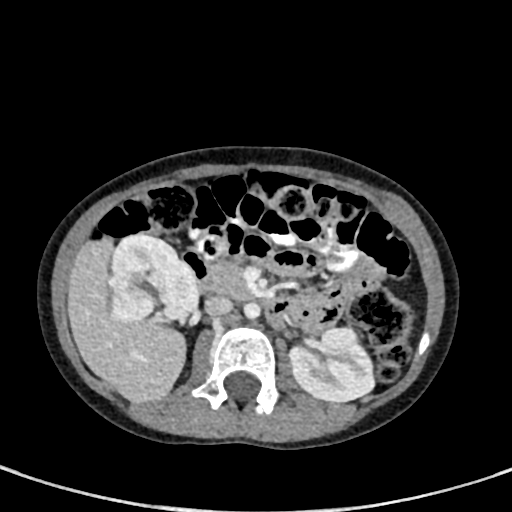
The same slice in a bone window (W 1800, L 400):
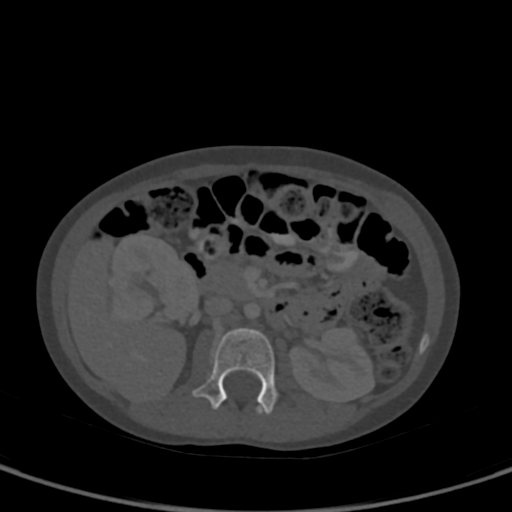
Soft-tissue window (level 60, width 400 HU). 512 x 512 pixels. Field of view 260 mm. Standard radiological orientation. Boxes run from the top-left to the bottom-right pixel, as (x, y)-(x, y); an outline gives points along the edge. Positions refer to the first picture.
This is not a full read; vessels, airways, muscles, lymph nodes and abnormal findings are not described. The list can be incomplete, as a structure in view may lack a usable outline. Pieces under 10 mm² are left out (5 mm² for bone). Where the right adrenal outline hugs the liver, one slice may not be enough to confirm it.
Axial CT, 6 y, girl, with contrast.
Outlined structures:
Spinal canal: (224, 370)-(260, 401)
Liver: outline (102, 238) (108, 238) (113, 244) (107, 278) (111, 292) (109, 317) (119, 323) (161, 324) (178, 330) (184, 337) (185, 361) (171, 390) (162, 399) (142, 403) (126, 399) (92, 370) (76, 344) (68, 316) (71, 272) (83, 245) (88, 240); 26.2 cm²
Pancreas: (214, 262)-(253, 300); 2.8 cm²
Duodenum: outline (189, 246) (192, 246) (208, 262) (214, 264) (214, 293) (199, 293) (199, 286) (196, 276) (182, 258) (183, 251); 2.3 cm²
Small intestine: outline (248, 167) (276, 170) (313, 180) (307, 189) (289, 183) (274, 193) (271, 206) (288, 220) (306, 216) (323, 222) (331, 216) (348, 220) (358, 212) (378, 210) (409, 243) (413, 260) (407, 276) (403, 279) (387, 278) (374, 287) (352, 294) (345, 301) (338, 323) (320, 335) (305, 333) (287, 316) (284, 329) (272, 328) (257, 300) (319, 290) (333, 283) (336, 276) (327, 269) (308, 277) (279, 276) (258, 265) (240, 265) (229, 260) (212, 262) (192, 243) (188, 229) (196, 207) (193, 186) (201, 183) (210, 186) (216, 177) (230, 173) (244, 178); 49.4 cm²
Large intestine: outline (169, 179) (183, 182) (194, 193) (193, 213) (185, 229) (161, 237) (147, 233) (129, 233) (118, 241) (107, 236) (95, 240) (88, 237) (91, 228) (112, 204) (132, 192); (205, 177)-(212, 185); (238, 169)-(245, 177); outline (316, 182) (330, 184) (361, 194) (369, 199) (370, 207) (356, 212) (349, 219) (341, 219) (331, 215) (325, 220) (321, 220) (311, 215) (288, 218) (281, 215) (272, 205) (275, 195) (282, 188) (297, 186) (306, 191); outline (380, 285) (409, 304) (415, 311) (408, 339) (412, 356) (399, 379) (391, 385) (380, 383) (375, 378) (374, 353) (370, 341) (344, 312) (347, 301) (354, 294); 29.6 cm²
Right kidney: outline (135, 234) (162, 240) (190, 269) (197, 284) (194, 311) (164, 304) (149, 282) (139, 281) (136, 285) (154, 301) (151, 312) (136, 321) (124, 322) (111, 317) (112, 290) (109, 279) (112, 275) (112, 254) (124, 237); 14.5 cm²
Left kidney: outline (339, 327) (350, 328) (366, 351) (371, 361) (375, 385) (369, 392) (357, 398) (348, 401) (328, 401) (314, 397) (297, 383) (292, 373) (289, 351) (300, 345) (320, 359) (327, 358) (330, 354) (323, 345) (322, 335) (327, 330); 11.5 cm²
Bones: outline (236, 328) (259, 331) (271, 346) (277, 397) (268, 414) (257, 412) (256, 408) (259, 403) (256, 398) (262, 383) (254, 373) (245, 369) (231, 371) (224, 377) (222, 383) (227, 397) (216, 409) (211, 406) (207, 398) (196, 397) (192, 394) (193, 390) (207, 380) (212, 371) (214, 351) (221, 337); (419, 334)-(429, 353)
Skin surface: outline (219, 146) (301, 147) (349, 158) (406, 189) (438, 225) (451, 252) (458, 278) (455, 329) (445, 358) (430, 384) (410, 407) (394, 419) (347, 441) (307, 449) (161, 443) (134, 435) (106, 420) (76, 394) (59, 372) (42, 335) (37, 305) (40, 261) (56, 227) (83, 198) (133, 168) (171, 154)